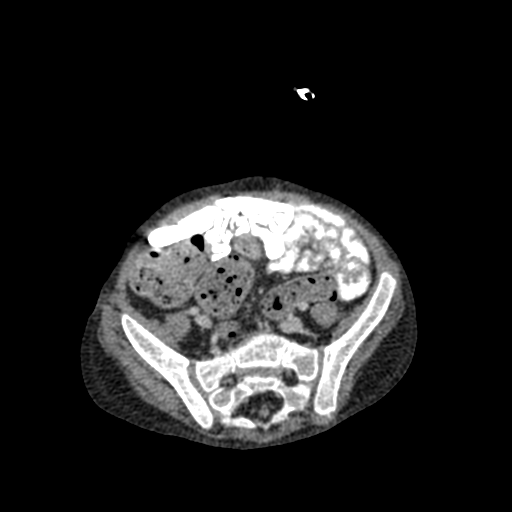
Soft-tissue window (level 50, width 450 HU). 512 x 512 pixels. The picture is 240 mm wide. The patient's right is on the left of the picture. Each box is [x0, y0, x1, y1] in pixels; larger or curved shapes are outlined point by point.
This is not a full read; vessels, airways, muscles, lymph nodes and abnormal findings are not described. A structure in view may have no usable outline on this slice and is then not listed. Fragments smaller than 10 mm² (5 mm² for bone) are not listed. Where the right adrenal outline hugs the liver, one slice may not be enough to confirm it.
Pediatric CT, axial slice, boy aged 4, with intravenous and oral contrast.
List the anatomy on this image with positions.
Small bowel: outline 229,196 258,197 289,205 314,205 338,215 360,234 367,247 371,270 367,289 358,297 341,301 340,280 334,273 266,274 263,241 246,231 232,238 229,241 230,252 215,261 211,261 210,243 199,232 160,247 153,247 147,241 146,235 153,229
Large bowel: outline 195,234 200,234 209,244 211,263 228,256 232,252 231,241 242,234 249,234 260,242 260,258 254,262 253,285 232,317 241,322 245,334 235,343 218,334 214,327 218,319 204,311 194,297 185,305 162,308 134,293 128,284 130,268 140,251 171,246; outline 314,273 331,274 337,279 339,296 335,302 305,301 295,306 286,316 280,319 271,319 261,310 259,302 269,290 280,284
Bone: outline 124,314 189,361 186,367 189,381 212,415 211,424 208,427 202,426 195,419 175,388 136,351 122,325 122,316; outline 260,335 283,338 317,352 315,385 303,408 289,411 266,430 260,426 247,427 224,422 225,416 212,407 196,376 196,362 229,354 with a hole 286,367 293,368 299,377 298,383 291,389 284,387 283,373 with a hole 229,370 236,376 238,385 233,389 222,389 218,379 with a hole 257,388 270,388 283,395 286,403 282,410 266,423 252,423 244,418 231,420 228,416 232,406; outline 384,272 395,280 385,312 358,345 345,365 336,393 335,408 329,414 320,414 315,410 315,399 322,375 324,348 339,339 358,320 370,302
Body surface (skin): outline 253,176 288,180 336,198 360,213 384,236 403,266 415,305 416,340 408,367 387,393 350,417 315,435 268,447 235,449 207,445 150,431 112,415 95,402 86,388 80,350 84,329 96,300 128,239 148,216 179,194